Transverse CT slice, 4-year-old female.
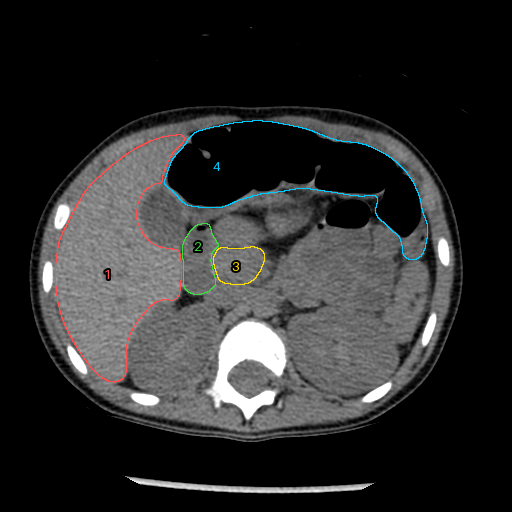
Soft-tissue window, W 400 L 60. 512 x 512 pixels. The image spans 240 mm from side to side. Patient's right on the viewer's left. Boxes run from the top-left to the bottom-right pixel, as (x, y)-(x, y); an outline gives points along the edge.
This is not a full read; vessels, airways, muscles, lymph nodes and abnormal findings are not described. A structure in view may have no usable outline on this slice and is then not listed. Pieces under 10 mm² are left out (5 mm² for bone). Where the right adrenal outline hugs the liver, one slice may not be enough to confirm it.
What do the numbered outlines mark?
1: liver
2: duodenum
3: pancreas
4: large intestine
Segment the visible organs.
- Spinal canal: (229, 360)-(273, 397)
- Liver: outline (176, 134) (181, 134) (184, 140) (169, 158) (162, 181) (141, 195) (136, 218) (152, 243) (179, 251) (179, 295) (173, 300) (155, 302) (141, 316) (127, 341) (125, 375) (118, 381) (108, 381) (89, 366) (62, 320) (55, 286) (58, 241) (82, 194) (98, 176) (134, 148) (153, 139)
- Gallbladder: (138, 186)-(185, 247)
- Spleen: outline (424, 293) (426, 295) (426, 300) (413, 337) (408, 342) (401, 343) (398, 341) (393, 326) (403, 324) (406, 321) (410, 308)
- Stomach: outline (308, 202) (312, 202) (314, 205) (315, 212) (312, 219) (294, 233) (270, 241) (228, 246) (218, 240) (212, 228) (219, 219) (231, 213) (294, 208)
- Pancreas: (213, 246)-(264, 284)
- Duodenum: (182, 223)-(218, 294)
- Small intestine: outline (292, 192) (315, 193) (304, 201) (298, 203) (286, 203) (259, 209) (228, 211) (213, 219) (199, 220) (192, 223) (188, 222) (188, 216) (183, 208) (184, 206) (186, 206) (199, 210) (216, 210) (234, 206) (254, 197); outline (342, 197) (366, 200) (373, 216) (396, 237) (401, 257) (407, 261) (422, 261) (428, 268) (427, 287) (411, 303) (401, 322) (390, 323) (375, 311) (345, 303) (298, 307) (274, 282) (273, 271) (280, 257) (292, 243) (314, 227) (333, 200)
- Large intestine: outline (252, 120) (289, 124) (337, 140) (366, 144) (395, 160) (413, 181) (427, 223) (427, 238) (421, 256) (408, 259) (403, 255) (399, 237) (375, 213) (377, 198) (374, 195) (296, 188) (253, 195) (222, 207) (198, 207) (182, 202) (164, 184) (172, 158) (194, 132)
- Right kidney: outline (160, 303) (177, 308) (208, 303) (220, 314) (217, 340) (207, 363) (186, 385) (166, 393) (138, 387) (132, 381) (128, 362) (128, 348) (134, 332)
- Left kidney: outline (320, 306) (355, 308) (374, 313) (384, 320) (398, 348) (397, 367) (385, 381) (360, 393) (335, 395) (303, 376) (290, 354) (288, 324) (295, 314) (309, 313)
- Skeleton: (42, 262)-(52, 291); (54, 205)-(69, 228); (67, 346)-(86, 373); (131, 393)-(158, 405); outline (247, 321) (260, 323) (269, 328) (283, 344) (285, 355) (285, 364) (279, 375) (260, 361) (247, 358) (239, 361) (227, 373) (227, 382) (246, 398) (252, 398) (266, 390) (274, 392) (272, 402) (262, 404) (248, 418) (234, 403) (221, 399) (217, 406) (214, 396) (209, 393) (219, 369) (219, 351) (224, 338) (234, 327); (363, 382)-(391, 401); (422, 314)-(436, 345); (438, 239)-(449, 265)
- Outer skin contour: outline (188, 106) (250, 109) (319, 106) (355, 112) (374, 118) (404, 136) (439, 177) (453, 208) (461, 244) (463, 279) (459, 305) (445, 344) (429, 374) (400, 403) (374, 421) (339, 433) (263, 441) (175, 433) (126, 421) (103, 411) (73, 387) (52, 361) (36, 326) (28, 283) (32, 242) (46, 203) (66, 175) (115, 130) (154, 112)